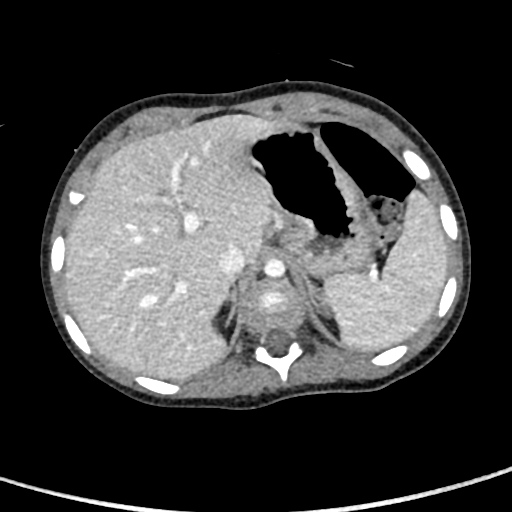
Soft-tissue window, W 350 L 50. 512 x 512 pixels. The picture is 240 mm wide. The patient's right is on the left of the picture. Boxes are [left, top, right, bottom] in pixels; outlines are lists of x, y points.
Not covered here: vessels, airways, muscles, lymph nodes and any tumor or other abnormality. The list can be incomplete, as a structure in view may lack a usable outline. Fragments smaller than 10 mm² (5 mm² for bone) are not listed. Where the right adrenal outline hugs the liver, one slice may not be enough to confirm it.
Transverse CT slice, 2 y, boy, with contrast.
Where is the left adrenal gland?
Outline 298,268 303,269 311,280 322,287 323,293 332,315 330,320 322,317 315,312 307,292 305,281 303,277 297,272.
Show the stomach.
Outline 292,126 305,126 314,132 326,155 359,198 371,247 367,261 358,267 314,278 280,244 286,228 284,216 269,206 245,168 241,155 246,142 256,134.
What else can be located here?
- Spinal canal: [265, 329, 290, 355]
- Liver: outline 225,114 247,114 296,123 260,131 252,135 241,149 241,164 263,197 271,222 255,259 229,285 211,320 225,343 225,350 212,365 182,377 155,378 130,371 113,363 97,348 72,306 66,284 66,262 74,224 96,173 113,154 149,136
- Spleen: outline 415,190 421,192 433,208 444,242 445,276 437,302 418,329 399,343 375,349 349,345 342,339 324,291 324,282 350,272 371,280 381,277 403,231 408,198
- Large intestine: outline 325,119 344,119 366,127 400,157 417,180 417,186 407,195 401,227 395,238 382,248 374,245 366,227 359,193 318,139 313,124
- Right adrenal gland: [224, 283, 237, 328]
- Bones: [51, 237, 64, 270]; [65, 315, 89, 353]; [70, 192, 83, 203]; [136, 377, 178, 394]; outline 294,343 297,344 301,352 289,365 284,380 275,368 267,363 259,361 256,358 256,350 259,347 263,348 267,354 272,358 282,358 289,353 289,349; [264, 294, 280, 305]; [372, 346, 406, 365]; [404, 151, 429, 178]; [439, 278, 456, 316]; [440, 205, 457, 238]
- Skin surface: outline 282,80 315,80 368,94 398,112 435,151 455,187 469,232 471,279 461,320 447,344 428,363 410,375 372,391 305,395 253,409 162,407 129,397 93,375 72,354 48,308 40,273 40,242 56,185 84,137 105,116 125,104 156,94 224,93